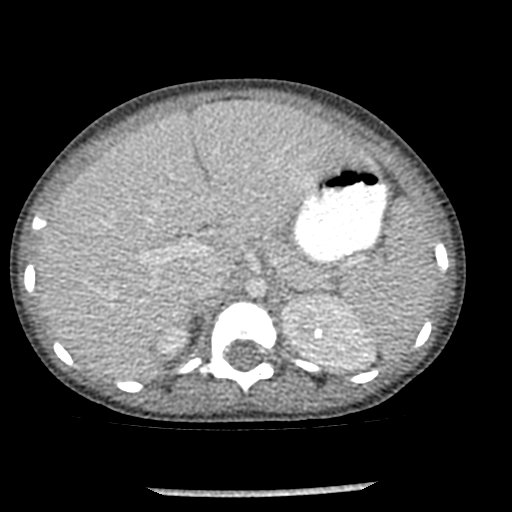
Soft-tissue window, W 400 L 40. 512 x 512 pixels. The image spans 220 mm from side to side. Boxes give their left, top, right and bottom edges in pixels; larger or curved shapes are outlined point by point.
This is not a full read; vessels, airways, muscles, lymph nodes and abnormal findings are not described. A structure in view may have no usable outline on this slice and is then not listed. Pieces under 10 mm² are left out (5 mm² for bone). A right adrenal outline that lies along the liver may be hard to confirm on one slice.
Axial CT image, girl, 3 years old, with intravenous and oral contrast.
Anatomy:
| Structure | Location |
|---|---|
| Liver | outline (232, 99) (273, 102) (322, 118) (361, 146) (381, 171) (358, 163) (332, 168) (309, 187) (284, 221) (248, 239) (217, 291) (211, 297) (199, 300) (183, 319) (158, 330) (153, 336) (151, 349) (160, 372) (156, 380) (139, 383) (103, 375) (80, 361) (62, 344) (51, 329) (42, 306) (38, 260) (54, 201) (72, 178) (118, 141) (176, 112) |
| Right kidney | left=154, top=328, right=187, bottom=356 |
| Spinal canal | left=226, top=339, right=261, bottom=370 |
| Pancreas | outline (279, 241) (286, 241) (302, 260) (313, 266) (323, 267) (340, 264) (337, 283) (330, 289) (320, 290) (299, 290) (290, 286) (277, 274) (266, 255) (266, 251) (270, 245) |
| Left kidney | outline (312, 293) (337, 297) (357, 313) (375, 341) (376, 357) (372, 366) (358, 372) (338, 371) (304, 357) (291, 346) (282, 328) (282, 312) (292, 300) |
| Stomach | outline (346, 164) (375, 170) (389, 186) (379, 240) (371, 249) (337, 261) (310, 261) (296, 250) (290, 240) (292, 221) (313, 185) (330, 171) |
| Spleen | outline (401, 196) (409, 199) (431, 239) (436, 285) (429, 311) (408, 350) (397, 359) (387, 360) (369, 324) (340, 291) (339, 281) (349, 259) (384, 246) (390, 206) |
| Skeleton | left=24, top=265, right=34, bottom=291; left=32, top=217, right=45, bottom=229; left=54, top=342, right=72, bottom=364; left=117, top=381, right=141, bottom=392; left=179, top=358, right=200, bottom=372; outline (239, 302) (254, 304) (264, 310) (271, 319) (275, 330) (275, 339) (270, 348) (264, 347) (253, 339) (236, 338) (222, 351) (222, 357) (235, 370) (248, 372) (262, 363) (268, 364) (273, 370) (269, 377) (258, 379) (245, 390) (234, 379) (219, 378) (211, 371) (202, 372) (200, 370) (211, 362) (212, 333) (219, 315) (232, 304); left=295, top=360, right=318, bottom=371; left=351, top=370, right=377, bottom=383; left=415, top=322, right=431, bottom=346; left=435, top=244, right=448, bottom=270 |
| Outer skin contour | outline (222, 78) (288, 80) (322, 88) (355, 102) (387, 124) (412, 148) (437, 179) (453, 207) (465, 253) (463, 300) (453, 331) (439, 354) (423, 371) (391, 397) (369, 409) (330, 419) (264, 423) (173, 423) (135, 418) (99, 405) (65, 385) (42, 362) (22, 328) (11, 290) (10, 249) (20, 211) (47, 167) (83, 129) (116, 106) (166, 86) |